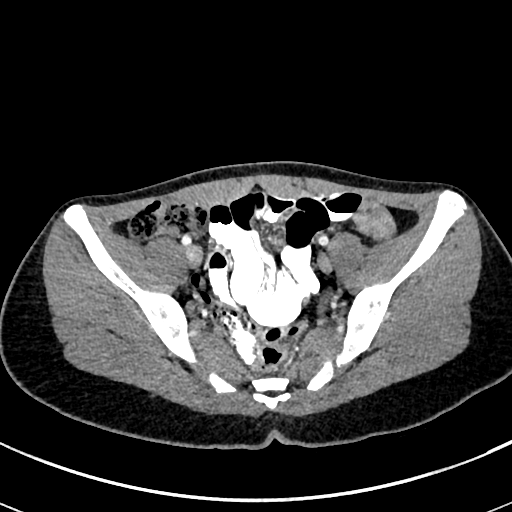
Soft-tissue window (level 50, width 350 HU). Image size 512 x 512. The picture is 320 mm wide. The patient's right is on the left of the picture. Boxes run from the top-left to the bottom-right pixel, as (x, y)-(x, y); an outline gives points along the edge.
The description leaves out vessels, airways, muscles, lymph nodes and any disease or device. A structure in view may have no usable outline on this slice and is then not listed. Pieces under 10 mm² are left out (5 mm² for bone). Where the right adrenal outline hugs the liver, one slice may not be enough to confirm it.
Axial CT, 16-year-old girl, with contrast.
Structures:
Small intestine: outline (255, 190) (287, 199) (305, 195) (320, 198) (343, 191) (354, 191) (363, 197) (346, 220) (332, 221) (312, 236) (309, 264) (319, 280) (319, 292) (292, 322) (259, 324) (256, 327) (255, 341) (251, 346) (255, 357) (248, 364) (230, 345) (224, 332) (214, 325) (208, 309) (196, 301) (188, 278) (200, 269) (206, 291) (213, 294) (208, 260) (215, 251) (224, 255) (225, 276) (230, 278) (234, 260) (231, 251) (217, 243) (209, 233) (209, 207) (227, 204) with a hole (292, 206) (297, 209) (285, 221) (286, 243) (277, 254) (272, 254) (260, 245) (259, 234) (251, 227) (250, 220) (253, 216) (274, 222). The large intestine is at outline (155, 200) (166, 204) (183, 202) (193, 206) (205, 206) (208, 210) (208, 224) (204, 235) (194, 240) (192, 234) (187, 231) (181, 238) (163, 234) (145, 241) (131, 239) (127, 231) (129, 218); outline (304, 317) (308, 319) (308, 325) (305, 333) (297, 344) (294, 344) (291, 341) (261, 342) (258, 341) (255, 337) (255, 333) (259, 326) (283, 326) (291, 324) (300, 318); outline (326, 285) (330, 285) (333, 288) (333, 293) (329, 300) (330, 316) (318, 317) (316, 313) (316, 304) (322, 289); outline (365, 199) (376, 200) (389, 210) (397, 227) (397, 232) (393, 237) (384, 241) (376, 241) (362, 235) (356, 230) (353, 222) (353, 214). The rectum is at outline (281, 342) (290, 342) (293, 344) (293, 350) (287, 363) (279, 370) (267, 375) (253, 374) (250, 371) (249, 367) (256, 360) (256, 353) (253, 349) (254, 344) (276, 344). Bones at outline (73, 205) (82, 207) (109, 256) (138, 287) (149, 292) (167, 294) (178, 303) (185, 316) (187, 338) (195, 361) (190, 362) (174, 353) (156, 333) (139, 304) (112, 282) (93, 262) (83, 240) (64, 218) (66, 210); outline (213, 373) (233, 387) (235, 390) (229, 392) (216, 391) (216, 389) (209, 379) (210, 375); outline (263, 378) (286, 378) (288, 382) (283, 389) (265, 389) (259, 391) (255, 388) (252, 381); outline (255, 393) (262, 394) (272, 398) (285, 393) (288, 393) (290, 396) (284, 401) (279, 400) (275, 407) (270, 408) (263, 402) (259, 402) (254, 399) (253, 395); outline (328, 361) (331, 363) (332, 368) (332, 374) (329, 380) (316, 390) (308, 389) (307, 387) (311, 380); outline (447, 190) (463, 199) (466, 205) (463, 213) (448, 228) (435, 251) (396, 286) (367, 348) (349, 361) (338, 365) (336, 360) (343, 351) (348, 314) (356, 296) (366, 287) (388, 282) (409, 261) (431, 223) (439, 196). Skin surface at outline (281, 160) (321, 164) (390, 180) (438, 182) (464, 192) (510, 250) (510, 377) (438, 418) (400, 433) (335, 447) (308, 448) (274, 443) (256, 450) (207, 450) (151, 443) (74, 421) (31, 397) (1, 366) (1, 297) (35, 239) (64, 204) (83, 196) (143, 188) (206, 168).